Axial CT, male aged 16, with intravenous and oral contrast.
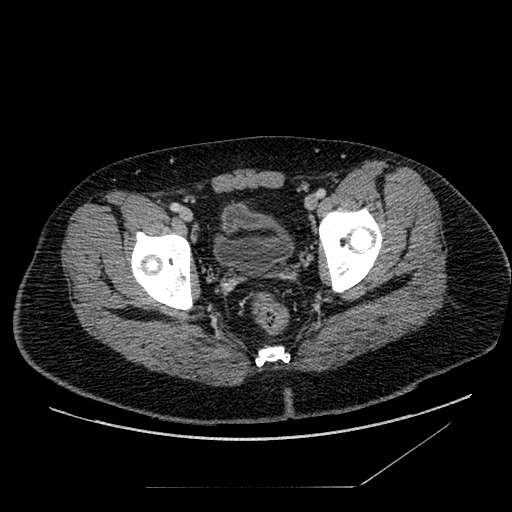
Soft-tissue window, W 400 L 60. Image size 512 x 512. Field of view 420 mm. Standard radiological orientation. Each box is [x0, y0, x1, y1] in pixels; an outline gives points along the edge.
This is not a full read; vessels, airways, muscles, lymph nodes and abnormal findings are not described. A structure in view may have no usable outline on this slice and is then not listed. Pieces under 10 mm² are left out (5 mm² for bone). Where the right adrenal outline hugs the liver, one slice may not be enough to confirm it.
On this slice:
| Organ or tissue | Where |
|---|---|
| Bladder | outline 238,205 267,215 288,232 292,245 283,258 257,270 229,267 219,261 216,255 216,240 222,216 228,208 |
| Rectum | outline 262,294 266,294 280,302 286,308 289,314 289,320 286,327 283,331 278,334 272,335 267,333 256,322 252,315 252,307 254,301 |
| Upper right femur | [146, 259, 157, 271] |
| Head of the left femur | outline 357,232 364,232 368,236 368,242 363,248 356,247 352,242 352,237 |
| Remaining bones | outline 140,232 149,236 175,234 186,241 189,247 191,291 191,305 188,308 179,309 156,300 136,280 132,270 132,252 with a hole 151,253 159,256 164,265 157,276 146,276 138,268 140,260; outline 276,347 282,348 283,351 288,355 289,359 287,361 284,361 282,359 275,359 266,360 260,365 257,364 256,360 259,353 262,350; outline 363,209 373,218 377,224 377,229 364,227 361,231 356,232 351,229 340,239 340,243 354,254 364,254 370,251 375,246 374,241 379,234 381,244 368,272 352,286 337,291 332,286 330,271 320,238 320,225 331,212 356,212 |
| Body surface (skin) | outline 249,136 302,136 367,144 419,162 451,183 487,221 510,259 510,291 492,348 485,355 379,405 346,415 324,415 250,427 187,425 143,417 78,395 36,372 16,344 12,325 14,301 40,232 62,200 90,174 118,160 163,148 |